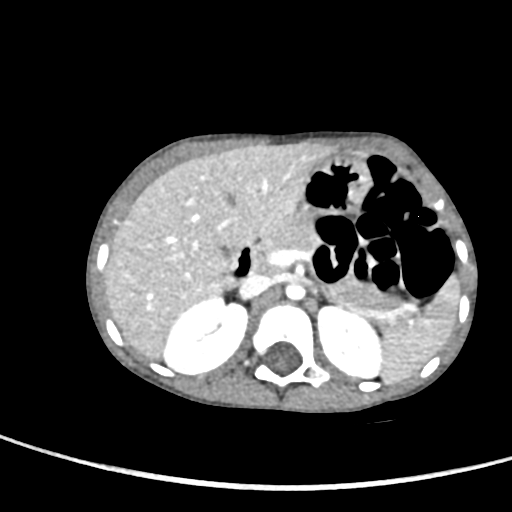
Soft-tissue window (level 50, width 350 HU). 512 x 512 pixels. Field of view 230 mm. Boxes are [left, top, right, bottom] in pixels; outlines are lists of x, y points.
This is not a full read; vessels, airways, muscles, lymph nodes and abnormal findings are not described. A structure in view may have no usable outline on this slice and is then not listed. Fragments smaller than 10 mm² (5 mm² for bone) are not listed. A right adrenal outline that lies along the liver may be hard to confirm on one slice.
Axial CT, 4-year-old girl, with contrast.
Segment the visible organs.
- Spinal canal: [264, 342, 301, 375]
- Liver: outline 277,144 331,144 340,147 311,168 296,201 279,203 261,227 237,245 216,293 191,303 176,315 167,330 160,356 152,359 143,355 116,325 106,285 110,249 131,206 154,179 178,164 231,150; 47.3 cm²
- Spleen: outline 453,274 459,281 459,302 455,322 446,341 416,373 396,384 386,385 381,376 383,338 413,324; 8.3 cm²
- Stomach: outline 339,153 357,157 365,164 368,179 362,194 347,211 316,211 305,207 301,202 301,194 309,175 322,161; 6.1 cm²
- Pancreas: outline 294,209 305,210 311,216 311,228 314,235 314,242 311,249 309,251 294,248 278,249 268,256 265,264 256,264 253,259 255,248 263,241 275,224 285,214; [326, 281, 402, 311]; outline 407,310 416,311 419,313 419,315 408,325 386,334 383,334 379,328 371,321 372,319 382,320 394,318; 7.9 cm²
- Duodenum: outline 284,202 292,202 295,204 295,207 285,212 254,246 251,252 251,260 256,266 255,270 235,287 231,289 225,289 223,287 223,283 236,249 245,240 257,234 261,230 270,214; 3.0 cm²
- Small intestine: outline 350,212 365,212 378,218 393,240 399,272 395,292 384,295 373,283 345,278 338,283 322,285 316,278 311,258 316,242 314,214; 11.5 cm²
- Large intestine: outline 375,151 390,156 411,177 435,212 453,248 453,271 422,305 412,302 402,292 398,247 386,224 376,215 359,209 370,184 366,156; 15.0 cm²
- Right kidney: outline 209,298 219,298 226,304 238,304 246,310 247,325 244,335 233,354 217,367 195,374 178,372 164,361 164,351 171,329 185,311; 9.4 cm²
- Left kidney: outline 325,306 364,318 371,325 378,337 381,349 381,366 374,377 361,378 350,375 327,358 322,348 317,324 318,311; 7.0 cm²
- Bones: [97, 244, 108, 269]; [106, 320, 122, 345]; [151, 363, 173, 376]; outline 285,305 299,308 309,319 312,332 313,360 329,375 328,379 316,387 309,381 291,381 279,385 272,381 260,379 255,375 256,370 264,365 276,375 285,377 294,372 303,362 299,350 289,341 276,341 263,352 259,352 253,342 263,315 270,309; [359, 382, 379, 391]; [421, 357, 439, 377]; [434, 200, 443, 209]; [456, 240, 467, 262]; [459, 296, 469, 322]
- Skin surface: outline 306,131 365,131 391,136 422,160 447,193 469,237 477,274 471,325 451,364 431,384 412,395 347,413 212,407 170,393 130,371 102,340 92,318 86,292 90,242 99,216 113,192 145,158 184,138 214,133